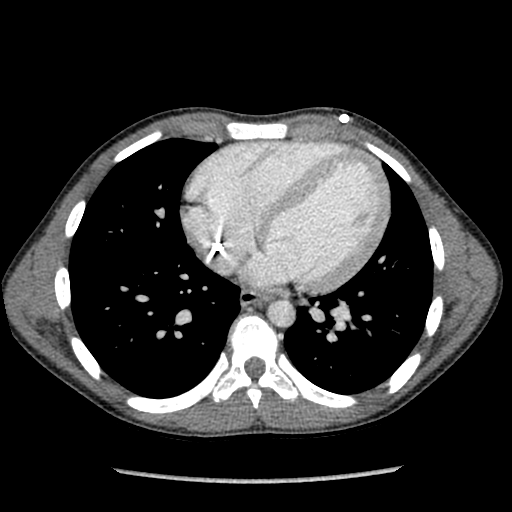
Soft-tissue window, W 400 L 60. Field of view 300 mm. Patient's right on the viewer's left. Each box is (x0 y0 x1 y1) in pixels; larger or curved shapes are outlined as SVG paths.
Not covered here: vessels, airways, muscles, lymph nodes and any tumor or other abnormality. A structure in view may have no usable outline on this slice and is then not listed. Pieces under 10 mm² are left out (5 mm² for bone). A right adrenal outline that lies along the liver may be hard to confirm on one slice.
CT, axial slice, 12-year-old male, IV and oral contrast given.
Outlined structures:
[{"structure": "spinal canal", "location": ["(244 358 264 377)"]},
{"structure": "right lung", "location": ["outline M175 138L214 145V149L194 166L183 181L177 214L185 244L195 257L211 272L239 289V309L227 328L217 358L204 376L174 395L150 397L115 379L84 342L72 311L70 253L86 208L108 174L138 151Z with a hole M160 205L166 208V218L157 229L152 209Z with a hole M183 271L190 276L186 282L176 275Z with a hole M122 284L127 285L130 291L122 293L118 289Z with a hole M135 293H146L151 299L140 304L132 297Z with a hole M183 307H188L194 316L190 324L181 328L184 336L177 340L168 333L158 341L154 337L155 332L171 323L174 314Z"]},
{"structure": "left lung", "location": ["outline M386 166L405 183L425 224L431 252V297L417 340L387 377L360 391H331L311 381L296 366L284 337L300 311L318 325L314 331L323 333L330 345L340 339V332L346 330L372 336L367 325L360 326L354 322L350 304L345 299L337 297L334 305L325 309L321 307L320 299L351 280L368 263L384 237L392 216V190Z with a hole M383 253L387 256L385 270L376 264Z with a hole M359 289L366 292L362 298L355 295Z with a hole M362 313H370L374 319L363 322L359 318Z"]},
{"structure": "heart", "location": ["outline M264 139L349 144L370 154L383 169L389 190V213L383 233L367 260L330 291L305 294L285 288L256 287L230 279L207 265L186 235L181 220V203L184 187L192 172L229 144Z"]},
{"structure": "esophagus", "location": ["(240 289 270 309)"]},
{"structure": "bones", "location": ["(54 269 69 306)", "outline M81 202L84 205L81 218L74 232L69 235L66 233V223L68 217L74 207Z", "outline M74 339L79 340L84 345L97 363L99 368L97 376L95 377L91 375L76 356L72 346V341Z", "outline M156 132L159 134V136L154 141L141 147L122 159H117V155L122 150L146 136Z", "outline M248 316L260 318L276 336V361L281 356L285 357L312 384L334 394L347 396L352 402L344 407H330L311 401L300 393L286 399L274 389L259 383L266 365L261 358L252 356L243 364L250 383L235 389L225 399L217 401L210 392L188 407L163 413L141 411L129 403L132 398L162 400L179 396L202 382L222 355L229 363L234 352L232 335L236 325Z", "(228 123 285 139)", "(248 388 261 406)", "outline M370 145L383 151L398 162L406 171L409 178H403L385 161L375 154L369 148Z", "outline M415 355L419 357V362L414 371L403 385L397 390L392 391L390 388V381L393 374L406 360Z", "(426 298 441 333)", "(430 229 443 267)"]},
{"structure": "skin surface", "location": ["outline M193 106L246 114L331 107L359 114L405 145L490 242L502 272L501 295L492 316L470 347L399 410L366 425L318 435H168L137 427L106 413L44 368L17 341L1 299V275L64 185L98 147L126 127L158 112Z"]}]